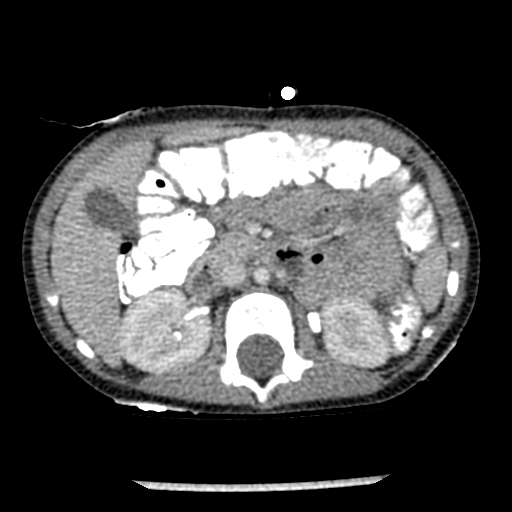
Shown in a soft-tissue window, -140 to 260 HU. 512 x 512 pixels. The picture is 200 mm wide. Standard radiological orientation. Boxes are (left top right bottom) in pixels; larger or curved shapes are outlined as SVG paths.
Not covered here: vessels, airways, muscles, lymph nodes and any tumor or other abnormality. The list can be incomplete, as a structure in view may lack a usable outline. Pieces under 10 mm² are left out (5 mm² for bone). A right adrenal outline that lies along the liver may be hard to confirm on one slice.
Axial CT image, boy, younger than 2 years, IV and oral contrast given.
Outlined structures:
The vertebral canal is at outline M254 334H267L273 337L281 345L284 354L279 366L270 374L262 377L253 375L243 369L236 357L238 348L242 342Z. Liver at outline M134 140H150L154 146L137 180L133 203L107 185L88 187L80 202L81 211L94 226L119 237L115 277L116 348L120 366L116 368L70 325L54 281L51 241L56 217L75 181L107 152Z; outline M241 126H250L254 128L250 131L243 133H237L233 135H227L200 141L185 142L175 145H164L160 140L165 135L171 132L189 128H224Z; area 17.8 cm². Gallbladder at outline M95 187H105L119 195L129 204L135 218V232L132 235L122 236L106 231L97 226L85 214L82 208V201L87 191Z; area 2.9 cm². Spleen: outline M439 242H441L445 248L447 272L441 299L436 309L432 313H428L418 298L412 275L420 257Z; area 2.7 cm². Pancreas: outline M231 232H242L245 234H249L270 242L271 246L262 254L258 262L248 263L237 257L234 252L222 241V236L224 234Z; area 1.5 cm². The duodenum is at outline M218 246H225L229 249L233 255V261L227 263L221 271L219 277V282L222 287L221 291L209 299L200 301L187 291L184 282L191 265L204 253Z; outline M279 244H292L298 246L303 250L305 254V263L303 271L300 277L295 281H292L290 279L288 273L283 268L268 265L263 259L264 255L267 252Z; area 4.2 cm². Small bowel: outline M382 178L391 181L399 202L400 213L394 225L408 271L400 289L379 303L352 295H332L313 310L295 299L292 287L304 272L306 248L331 240L334 237L332 233L301 237L259 221L232 229L216 222L210 211L222 202L242 196L261 201L277 188L306 187L318 180L336 190L359 193Z; area 21.5 cm². Large bowel at outline M267 128L364 140L398 154L414 167L429 193L439 218V240L421 253L414 265L406 260L396 227L402 212L400 200L394 183L388 177H380L369 188L360 191L338 189L321 178L307 185L279 186L262 199L240 195L211 206L208 210L215 226L213 241L190 264L183 284L147 291L123 307L117 289L118 245L137 234L136 190L155 153L161 148L236 137Z; outline M408 283L411 284L423 312V322L413 347L409 351L394 357L392 356V341L388 328L386 310Z; area 39.6 cm². The right kidney is at outline M165 288H177L185 294L184 319L209 316L212 331L207 349L201 357L170 371L151 373L134 367L122 358L118 349V332L124 312L136 299Z; area 9.1 cm². Left kidney at outline M338 296L363 300L382 317L389 334L390 353L387 360L378 367H354L340 361L327 351L324 345L321 307L328 298Z; area 6.2 cm². The bone is at (47 295 57 305); (77 340 93 357); outline M255 292L270 294L283 301L291 318L293 347L304 360L312 362L298 380L290 379L285 383L276 384L263 401H260L249 387L235 386L232 383L227 385L220 376V368L226 361L227 352V313L236 300Z with a hole M253 333L269 334L280 343L284 351L283 372L275 376L265 388H260L253 380L242 375L236 359L239 343Z; (422 327 432 337); (447 271 458 295). Body surface (skin): outline M194 104L258 108L337 104L366 108L406 126L441 159L463 192L473 216L479 239V280L467 322L454 345L425 379L395 397L367 405L275 414L192 413L156 403L124 404L115 401L79 377L50 348L32 316L22 270L24 225L36 193L63 157L101 122L148 106Z.